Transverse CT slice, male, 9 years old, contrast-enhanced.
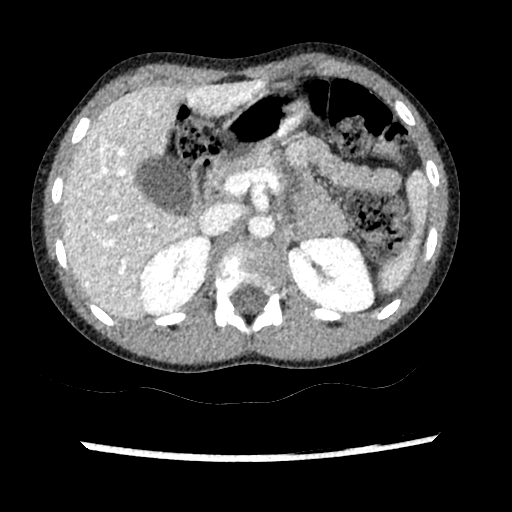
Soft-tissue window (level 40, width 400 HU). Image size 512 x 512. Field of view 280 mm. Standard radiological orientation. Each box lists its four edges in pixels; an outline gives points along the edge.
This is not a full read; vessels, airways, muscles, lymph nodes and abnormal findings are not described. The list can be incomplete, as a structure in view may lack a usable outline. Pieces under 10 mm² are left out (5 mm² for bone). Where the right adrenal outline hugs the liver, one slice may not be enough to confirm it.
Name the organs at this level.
Spinal canal, liver, gallbladder, spleen, stomach, pancreas, duodenum, small intestine, large intestine, right kidney and left kidney.
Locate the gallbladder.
Outline (154, 154) (172, 156) (180, 161) (188, 171) (194, 186) (194, 204) (187, 215) (177, 216) (164, 211) (143, 196) (136, 187) (134, 172) (137, 165) (144, 158).
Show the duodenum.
Outline (204, 155) (209, 155) (218, 158) (221, 160) (221, 162) (211, 173) (207, 184) (208, 195) (212, 204) (199, 219) (195, 220) (193, 218) (193, 211) (196, 205) (196, 185) (192, 176) (191, 167) (198, 158).
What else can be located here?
Spinal canal: left=231, top=285, right=265, bottom=313
Liver: outline (258, 79) (268, 84) (220, 115) (198, 113) (182, 100) (173, 116) (163, 152) (148, 153) (136, 163) (131, 177) (136, 191) (149, 204) (170, 216) (189, 216) (197, 232) (164, 243) (139, 269) (136, 298) (144, 317) (129, 319) (99, 306) (87, 295) (74, 274) (62, 227) (70, 162) (97, 116) (119, 97) (144, 88) (196, 87)
Spleen: outline (415, 169) (423, 172) (428, 184) (428, 211) (421, 246) (417, 259) (405, 282) (396, 291) (383, 294) (376, 288) (379, 270) (388, 261) (398, 256) (407, 247) (412, 238) (412, 218) (407, 198) (406, 182)
Stomach: outline (276, 87) (291, 88) (299, 95) (304, 108) (301, 121) (293, 130) (264, 149) (252, 153) (241, 152) (224, 134) (223, 123) (248, 101) (265, 90)
Pancreas: outline (251, 154) (268, 154) (272, 159) (273, 170) (264, 166) (253, 166) (236, 171) (230, 174) (224, 181) (224, 187) (234, 196) (234, 201) (218, 202) (212, 200) (209, 191) (210, 180) (218, 167) (228, 160)
Small intestine: outline (309, 135) (328, 143) (349, 162) (367, 164) (372, 169) (393, 168) (402, 176) (396, 191) (364, 185) (341, 187) (324, 177) (312, 162) (309, 163) (317, 183) (342, 210) (348, 227) (346, 235) (300, 237) (288, 221) (279, 182) (280, 156) (290, 142); outline (378, 142) (386, 142) (398, 148) (405, 158) (405, 164) (399, 166) (389, 159) (371, 157) (370, 153) (373, 147)
Large intestine: outline (182, 102) (198, 116) (212, 122) (219, 128) (232, 147) (228, 155) (219, 157) (209, 153) (203, 153) (192, 162) (189, 168) (179, 158) (174, 146) (173, 124) (178, 107); outline (309, 76) (347, 78) (374, 92) (408, 129) (412, 140) (410, 154) (405, 155) (393, 143) (381, 140) (373, 145) (367, 157) (349, 157) (340, 153) (308, 125) (306, 107) (297, 85) (301, 79); outline (353, 187) (398, 193) (404, 201) (410, 222) (409, 240) (400, 252) (386, 261) (377, 263) (368, 256) (346, 217) (342, 206) (342, 195)
Right kidney: outline (197, 234) (206, 236) (210, 242) (202, 284) (192, 297) (177, 309) (161, 315) (147, 313) (139, 300) (139, 277) (144, 266) (154, 254) (168, 244)
Left kidney: outline (315, 237) (342, 237) (357, 246) (374, 295) (374, 300) (368, 307) (352, 312) (330, 309) (315, 302) (298, 288) (290, 271) (288, 253) (303, 240)
Bones: left=51, top=178, right=62, bottom=202; left=55, top=240, right=66, bottom=267; left=72, top=118, right=89, bottom=143; left=90, top=304, right=113, bottom=325; left=155, top=311, right=185, bottom=326; outline (239, 253) (241, 257) (239, 260) (238, 268) (249, 275) (240, 281) (230, 292) (228, 299) (234, 308) (234, 314) (242, 319) (245, 327) (248, 330) (247, 332) (242, 331) (227, 322) (224, 326) (218, 325) (215, 318) (218, 290) (215, 283) (216, 279) (220, 278) (223, 280) (230, 276) (229, 274) (224, 276) (222, 275) (222, 271) (225, 267) (222, 262) (226, 256) (229, 258) (232, 255) (237, 255); outline (273, 294) (277, 294) (279, 296) (278, 303) (282, 317) (281, 323) (278, 325) (274, 325) (272, 323) (268, 326) (263, 326) (257, 330) (254, 330) (252, 328) (254, 322) (258, 316) (264, 312) (264, 307); left=313, top=307, right=340, bottom=320; left=377, top=299, right=400, bottom=319; left=396, top=102, right=414, bottom=125; left=426, top=160, right=439, bottom=186; left=426, top=228, right=437, bottom=259
Skin surface: outline (305, 42) (345, 46) (377, 63) (420, 102) (447, 144) (457, 174) (459, 223) (451, 262) (430, 303) (410, 325) (375, 349) (343, 363) (311, 369) (236, 365) (189, 373) (165, 371) (128, 361) (94, 344) (65, 318) (52, 301) (38, 272) (32, 248) (30, 214) (34, 181) (44, 153) (60, 126) (106, 71) (133, 56) (178, 52) (237, 58)